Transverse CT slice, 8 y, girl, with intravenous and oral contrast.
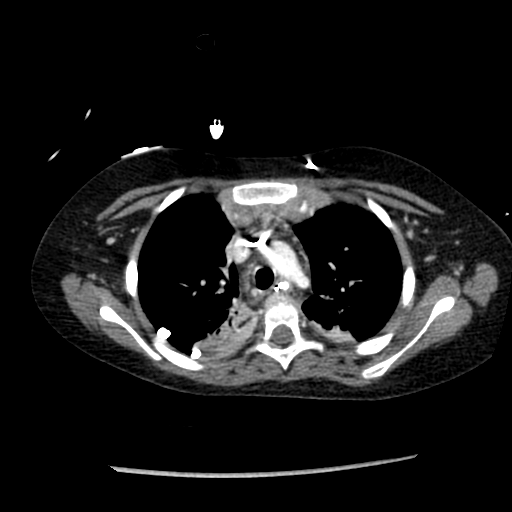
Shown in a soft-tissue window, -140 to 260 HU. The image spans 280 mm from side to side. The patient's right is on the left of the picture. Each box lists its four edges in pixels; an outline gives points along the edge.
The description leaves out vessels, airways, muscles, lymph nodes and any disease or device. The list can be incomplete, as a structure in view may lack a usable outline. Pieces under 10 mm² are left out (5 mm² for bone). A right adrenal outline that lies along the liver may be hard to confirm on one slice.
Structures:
- Spinal canal: left=271, top=324, right=293, bottom=344
- Right lung: outline (196, 194) (210, 198) (231, 228) (223, 248) (225, 262) (217, 267) (221, 276) (213, 293) (222, 294) (232, 283) (232, 270) (237, 276) (237, 293) (225, 309) (225, 318) (194, 341) (186, 352) (173, 345) (169, 340) (171, 331) (163, 325) (156, 327) (144, 310) (138, 287) (138, 264) (144, 243) (160, 214) (175, 202)
- Left lung: outline (339, 205) (359, 208) (373, 215) (389, 231) (401, 264) (401, 287) (395, 307) (382, 327) (363, 339) (357, 339) (337, 323) (329, 328) (323, 326) (302, 308) (314, 293) (312, 269) (310, 258) (294, 228) (319, 210)
- Esophagus: left=272, top=278, right=291, bottom=293
- Bones: outline (105, 305) (111, 308) (160, 358) (153, 358) (122, 325) (114, 321) (104, 319) (100, 315) (99, 311) (100, 308); left=126, top=260, right=137, bottom=295; outline (182, 188) (183, 192) (178, 198) (163, 209) (158, 211) (156, 210) (156, 208) (172, 192); outline (156, 343) (159, 343) (185, 356) (201, 367) (199, 369) (187, 369) (173, 363) (156, 348); left=232, top=182, right=297, bottom=205; outline (279, 303) (283, 303) (287, 306) (291, 305) (296, 310) (298, 319) (297, 326) (299, 329) (298, 338) (303, 341) (314, 342) (322, 346) (321, 349) (316, 347) (303, 349) (289, 361) (286, 367) (283, 367) (273, 357) (257, 349) (260, 344) (266, 344) (270, 348) (282, 350) (294, 345) (297, 342) (297, 339) (291, 328) (284, 323) (278, 324) (272, 330) (269, 337) (265, 338) (265, 315) (272, 306); outline (387, 334) (391, 334) (389, 341) (386, 345) (375, 353) (362, 354) (358, 351) (359, 347) (364, 342); outline (448, 296) (454, 299) (453, 305) (448, 310) (438, 314) (430, 322) (420, 336) (409, 347) (405, 349) (381, 375) (370, 377) (365, 377) (363, 375) (363, 372) (365, 370) (385, 361) (400, 352) (424, 327) (435, 304) (442, 298); left=368, top=200, right=393, bottom=227; left=403, top=268, right=414, bottom=304
- Skin surface: outline (150, 146) (240, 157) (302, 156) (340, 146) (369, 146) (399, 154) (429, 169) (510, 234) (510, 299) (490, 354) (471, 371) (436, 387) (394, 399) (353, 401) (182, 393) (134, 377) (84, 353) (60, 336) (39, 310) (31, 285) (34, 255) (50, 222) (75, 192) (122, 156)